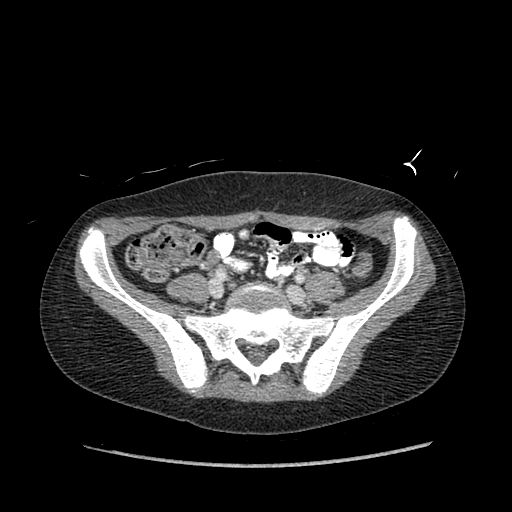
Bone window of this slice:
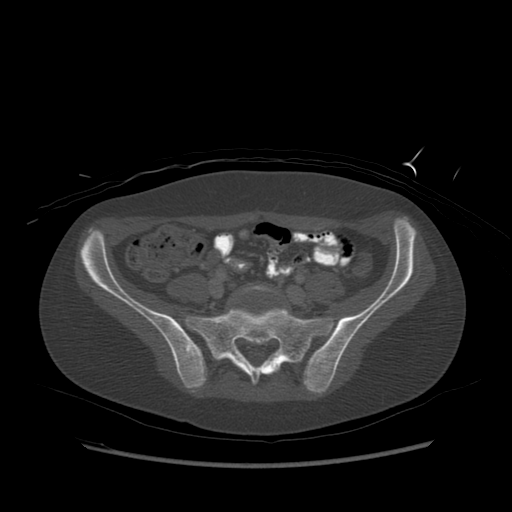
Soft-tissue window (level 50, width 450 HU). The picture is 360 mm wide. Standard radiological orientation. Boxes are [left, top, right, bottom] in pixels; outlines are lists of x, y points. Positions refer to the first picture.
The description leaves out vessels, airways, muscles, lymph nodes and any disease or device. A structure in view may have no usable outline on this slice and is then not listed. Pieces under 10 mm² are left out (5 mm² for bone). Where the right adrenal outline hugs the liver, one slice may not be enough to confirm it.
Axial CT, female aged 13, IV and oral contrast given.
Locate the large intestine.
Outline 163,224 180,226 203,237 207,242 206,248 212,249 217,254 219,262 207,270 202,270 197,265 175,267 163,282 149,281 138,270 130,269 124,259 124,252 128,244 133,239; [352, 253, 372, 277].
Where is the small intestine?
Outline 221,232 228,232 233,236 235,242 230,253 234,257 252,262 250,268 244,273 238,273 233,270 221,259 220,254 214,248 214,237; [238, 229, 249, 240]; outline 260,221 268,221 298,230 336,232 351,240 354,253 345,265 323,265 310,261 298,265 287,275 270,278 265,272 269,244 251,232 251,228.
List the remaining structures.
Bones: outline 90,228 102,233 109,269 120,287 142,305 171,316 199,347 206,372 205,381 199,387 188,388 184,385 176,370 171,350 156,327 90,277 79,253 89,235; outline 405,216 416,231 412,274 408,282 354,334 330,384 320,394 306,388 304,371 312,354 325,343 329,334 314,335 300,361 285,361 277,371 261,373 253,384 251,378 229,358 216,359 204,338 186,325 187,316 218,316 231,308 244,308 259,314 284,307 291,315 303,320 355,315 371,304 387,285 397,255 394,221 with a hole 239,337 256,343 275,338 280,346 256,367 237,349 234,341; [252, 286, 264, 290]
Skin surface: outline 223,170 328,174 384,188 414,204 445,242 463,286 463,328 455,353 442,375 425,391 395,407 326,427 278,435 243,435 203,429 117,403 81,387 65,375 54,362 44,341 40,324 40,295 52,258 71,226 91,207 106,200